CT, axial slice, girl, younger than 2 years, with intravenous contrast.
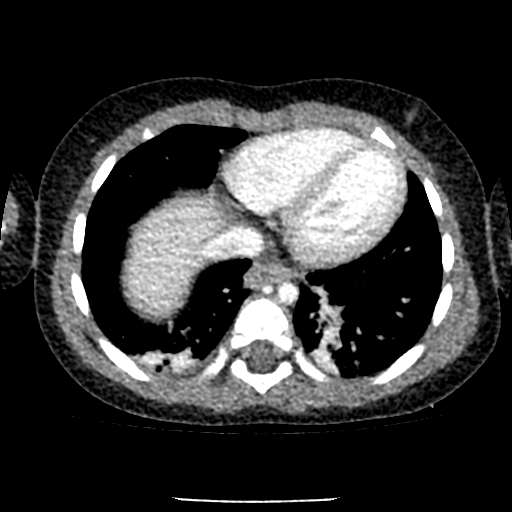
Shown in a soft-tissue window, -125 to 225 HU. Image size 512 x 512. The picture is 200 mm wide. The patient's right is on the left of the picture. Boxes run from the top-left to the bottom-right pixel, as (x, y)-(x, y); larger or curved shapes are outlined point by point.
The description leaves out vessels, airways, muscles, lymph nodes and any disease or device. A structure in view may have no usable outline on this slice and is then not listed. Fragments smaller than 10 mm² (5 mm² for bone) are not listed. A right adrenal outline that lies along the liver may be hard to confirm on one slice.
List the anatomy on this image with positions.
- Spinal canal: (246, 341)-(276, 372)
- Right lung: outline (184, 124) (234, 128) (242, 130) (245, 137) (217, 151) (218, 159) (205, 183) (174, 185) (125, 227) (115, 276) (117, 296) (122, 306) (143, 326) (168, 335) (179, 334) (167, 346) (154, 343) (138, 349) (126, 349) (102, 330) (84, 287) (82, 254) (88, 214) (98, 191) (122, 158) (166, 130); (134, 230)-(147, 243); outline (236, 260) (244, 260) (248, 263) (240, 282) (241, 288) (246, 290) (247, 294) (218, 341) (211, 348) (197, 353) (189, 343) (192, 328) (189, 325) (182, 326) (182, 316) (191, 309) (197, 284) (202, 276) (214, 266)
- Left lung: outline (411, 174) (425, 193) (439, 235) (439, 290) (420, 335) (388, 363) (374, 367) (358, 352) (364, 331) (357, 323) (351, 326) (345, 314) (350, 298) (355, 298) (357, 292) (351, 291) (342, 302) (338, 302) (332, 298) (332, 292) (324, 281) (314, 282) (311, 276) (326, 274) (356, 262) (388, 237) (410, 200) (408, 178) with a hole (375, 331) (394, 335) (396, 339) (380, 343) (373, 337)
- Heart: outline (314, 127) (346, 130) (383, 148) (400, 160) (406, 178) (403, 207) (389, 233) (357, 257) (326, 269) (297, 267) (226, 206) (213, 188) (219, 166) (244, 142) (269, 134)
- Esophagus: (256, 263)-(296, 282)
- Nipple region of the left breast: (404, 98)-(421, 126)
- Liver: outline (185, 189) (208, 193) (256, 233) (263, 240) (264, 248) (254, 256) (221, 259) (203, 266) (176, 316) (166, 323) (154, 325) (135, 315) (122, 297) (119, 278) (124, 242) (132, 222)
- Skeleton: (71, 274)-(87, 314); (73, 214)-(85, 252); (92, 156)-(115, 191); outline (101, 339) (108, 342) (128, 357) (136, 367) (148, 377) (148, 379) (137, 379) (118, 367) (104, 351) (100, 344); (205, 354)-(226, 373); (231, 298)-(291, 350); outline (236, 360) (241, 360) (244, 363) (246, 370) (251, 374) (273, 373) (283, 362) (287, 362) (290, 365) (291, 372) (270, 386) (263, 393) (261, 393) (252, 385) (239, 378) (232, 372) (231, 366); (296, 352)-(324, 380); (371, 127)-(394, 148); outline (420, 345) (423, 347) (421, 353) (415, 361) (405, 370) (386, 382) (374, 382) (401, 356) (412, 348); (424, 179)-(442, 215); (433, 284)-(452, 325); (442, 234)-(454, 271)
- Outer skin contour: outline (179, 77) (215, 78) (250, 84) (314, 78) (363, 80) (410, 94) (442, 119) (464, 146) (482, 177) (510, 206) (506, 210) (511, 239) (510, 293) (503, 304) (497, 336) (489, 355) (463, 384) (439, 402) (402, 416) (334, 425) (209, 427) (131, 415) (96, 398) (68, 374) (42, 333) (29, 293) (19, 286) (1, 283) (0, 229) (5, 207) (1, 207) (1, 203) (17, 184) (33, 178) (43, 169) (67, 131) (97, 102) (130, 86)